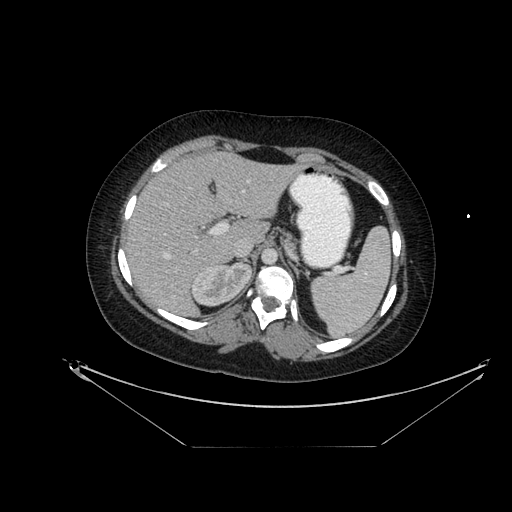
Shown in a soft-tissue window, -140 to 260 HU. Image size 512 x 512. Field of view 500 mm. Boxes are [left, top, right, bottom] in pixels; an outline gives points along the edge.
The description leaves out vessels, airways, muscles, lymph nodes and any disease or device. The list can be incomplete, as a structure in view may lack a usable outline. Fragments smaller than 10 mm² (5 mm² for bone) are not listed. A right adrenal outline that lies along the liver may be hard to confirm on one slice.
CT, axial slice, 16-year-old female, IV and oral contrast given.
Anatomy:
| Structure | Location |
|---|---|
| Spinal canal | [262, 296, 276, 309] |
| Liver | outline 213,151 228,151 267,164 308,163 282,192 275,213 264,218 270,226 259,243 245,255 208,265 195,275 189,291 199,314 183,316 150,302 134,282 126,258 129,221 142,189 155,175 176,162 |
| Spleen | outline 375,226 384,226 390,240 390,272 381,299 371,316 360,327 340,335 330,335 325,322 316,311 311,284 318,277 343,276 353,272 366,238 |
| Stomach | outline 308,166 333,173 347,192 354,212 351,234 342,258 336,264 325,268 311,267 301,257 300,231 296,223 298,206 288,193 290,184 |
| Pancreas | [280, 232, 298, 263] |
| Left adrenal gland | outline 289,261 298,270 305,273 308,276 309,280 302,272 298,274 297,278 297,274 291,267 |
| Right kidney | [191, 262, 251, 306] |
| Bones | outline 120,250 123,251 125,256 131,279 130,284 123,276 119,266 118,253; outline 133,196 135,196 136,201 131,215 128,218 126,218 126,206; [152, 160, 165, 171]; outline 159,309 194,322 206,323 201,327 190,330 164,317 158,311; [248, 290, 251, 295]; outline 272,266 283,269 291,278 293,286 291,295 286,300 286,302 283,303 286,310 285,315 281,318 273,319 262,329 260,327 258,316 252,308 254,299 257,297 260,299 262,308 266,312 274,311 282,303 276,297 266,293 266,289 262,285 263,282 258,276 262,269; [291, 300, 297, 319]; outline 344,337 349,338 350,342 347,345 334,351 325,352 317,347 318,344; outline 370,182 374,182 382,189 388,201 386,204 383,204 370,191; outline 393,285 396,288 394,298 386,311 381,315 383,303 390,288; [392, 231, 400, 255] |
| Skin surface | outline 196,110 233,110 269,117 331,118 365,131 395,157 423,200 435,246 435,277 429,307 418,332 398,355 380,365 329,379 270,383 177,365 137,349 110,327 96,303 86,268 86,229 94,199 110,171 143,136 171,118 |